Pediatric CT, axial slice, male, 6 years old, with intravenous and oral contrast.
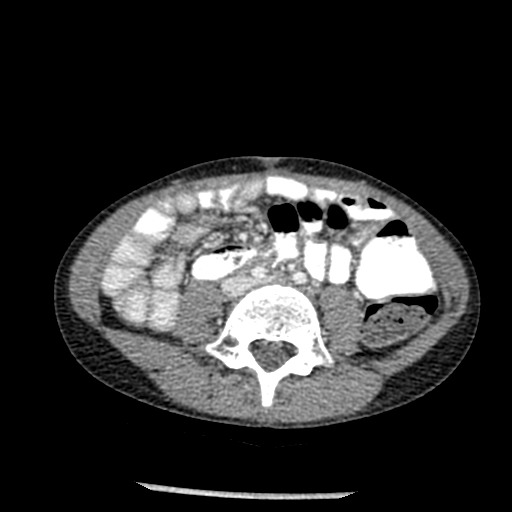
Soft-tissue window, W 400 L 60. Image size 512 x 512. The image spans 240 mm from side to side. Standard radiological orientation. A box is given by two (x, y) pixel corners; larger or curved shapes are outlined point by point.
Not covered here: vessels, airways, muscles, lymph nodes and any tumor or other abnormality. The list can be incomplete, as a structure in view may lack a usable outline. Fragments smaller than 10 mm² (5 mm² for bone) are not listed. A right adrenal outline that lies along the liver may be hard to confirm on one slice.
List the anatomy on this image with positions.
[{"structure": "small intestine", "location": ["outline (269, 175) (322, 186) (336, 190) (340, 195) (327, 201) (309, 196) (287, 199) (263, 195) (256, 200) (256, 210) (251, 213) (206, 210) (186, 215) (186, 220) (212, 228) (191, 245) (185, 256) (179, 285) (179, 309) (173, 328) (165, 332) (148, 329) (115, 314) (111, 299) (100, 288) (102, 273) (117, 243) (149, 203) (179, 190) (224, 186)"]},
{"structure": "large intestine", "location": ["outline (352, 195) (375, 198) (403, 218) (413, 230) (417, 248) (437, 283) (439, 290) (410, 293) (436, 293) (441, 306) (425, 327) (406, 339) (384, 347) (369, 348) (357, 337) (365, 304) (400, 293) (367, 297) (352, 282) (325, 283) (312, 278) (295, 260) (281, 261) (274, 267) (257, 257) (247, 267) (216, 281) (200, 281) (192, 276) (190, 268) (194, 261) (214, 246) (228, 242) (266, 246) (270, 241) (270, 231) (265, 211) (270, 203) (313, 199) (326, 204)"]},
{"structure": "bones", "location": ["outline (275, 284) (288, 286) (309, 301) (316, 314) (323, 345) (332, 351) (334, 362) (331, 367) (314, 365) (306, 375) (290, 372) (283, 376) (274, 389) (271, 404) (264, 406) (256, 371) (248, 366) (232, 368) (207, 351) (206, 346) (219, 338) (230, 314) (248, 294) with a hole (262, 337) (288, 341) (296, 346) (298, 353) (273, 372) (266, 372) (247, 349) (251, 341)"]},
{"structure": "skin surface", "location": ["outline (236, 156) (308, 157) (355, 168) (414, 200) (456, 237) (467, 252) (477, 276) (479, 318) (467, 352) (441, 383) (405, 405) (364, 419) (312, 429) (264, 429) (213, 423) (158, 409) (112, 389) (80, 365) (62, 337) (54, 310) (54, 279) (71, 241) (95, 215) (133, 190) (194, 164)"]}]